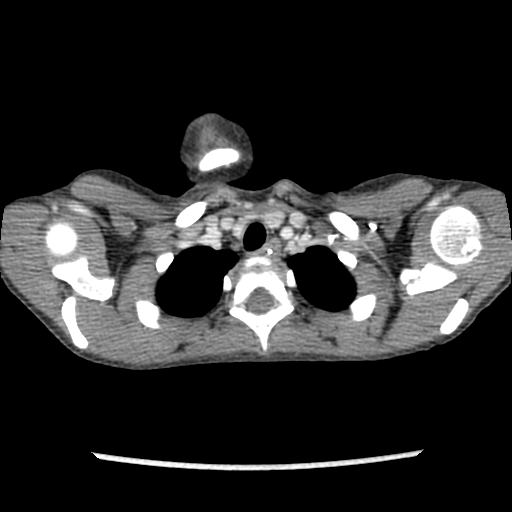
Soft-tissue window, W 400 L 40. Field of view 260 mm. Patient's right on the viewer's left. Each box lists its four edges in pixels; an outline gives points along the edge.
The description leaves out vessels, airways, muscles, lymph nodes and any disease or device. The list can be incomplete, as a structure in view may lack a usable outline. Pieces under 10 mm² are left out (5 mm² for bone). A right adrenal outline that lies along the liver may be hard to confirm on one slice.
CT, axial slice, female aged 9, IV and oral contrast given.
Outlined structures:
Right lung at outline (195, 246) (230, 250) (235, 253) (237, 260) (223, 276) (221, 293) (213, 307) (194, 317) (172, 315) (158, 303) (156, 288) (174, 259) (184, 250). Vertebral canal at left=245, top=287, right=274, bottom=313. Esophagus: left=256, top=237, right=281, bottom=258. The left lung is at outline (314, 245) (322, 245) (332, 251) (355, 282) (355, 296) (344, 309) (328, 311) (316, 307) (310, 304) (298, 289) (294, 272) (288, 266) (287, 260) (290, 256) (301, 253). Bone at left=46, top=224, right=76, bottom=254; outline (81, 257) (86, 259) (88, 271) (95, 278) (107, 278) (113, 280) (111, 295) (108, 298) (100, 300) (82, 295) (78, 293) (68, 282) (54, 275) (52, 270) (56, 265) (72, 262); outline (69, 297) (73, 297) (75, 299) (74, 309) (76, 324) (87, 341) (87, 345) (83, 348) (79, 347) (74, 343) (61, 314) (62, 305); left=136, top=300, right=158, bottom=328; left=156, top=253, right=173, bottom=272; left=176, top=202, right=205, bottom=227; left=201, top=150, right=237, bottom=169; left=224, top=276, right=231, bottom=289; outline (265, 271) (274, 272) (283, 283) (287, 298) (293, 307) (289, 313) (277, 321) (269, 330) (265, 349) (255, 331) (245, 322) (230, 313) (234, 305) (236, 286) (242, 275) (250, 272) (260, 274) with a hole (258, 285) (269, 289) (281, 304) (268, 313) (257, 316) (235, 305) (241, 302) (247, 294); left=246, top=257, right=269, bottom=266; left=286, top=270, right=294, bottom=285; left=330, top=212, right=357, bottom=239; left=338, top=251, right=356, bottom=267; left=351, top=294, right=375, bottom=320; left=400, top=263, right=455, bottom=295; left=430, top=206, right=481, bottom=264; outline (461, 298) (464, 299) (468, 304) (467, 311) (461, 321) (452, 331) (449, 333) (441, 332) (441, 325) (458, 300). Body surface (skin) at outline (206, 113) (221, 115) (246, 133) (252, 149) (247, 181) (253, 186) (288, 181) (311, 190) (331, 191) (378, 176) (407, 173) (469, 180) (493, 188) (510, 210) (510, 287) (456, 337) (430, 349) (388, 359) (227, 362) (161, 369) (124, 369) (80, 357) (64, 346) (1, 283) (2, 211) (20, 198) (57, 188) (91, 170) (118, 172) (157, 191) (177, 192) (186, 179) (181, 158) (182, 138) (189, 124).